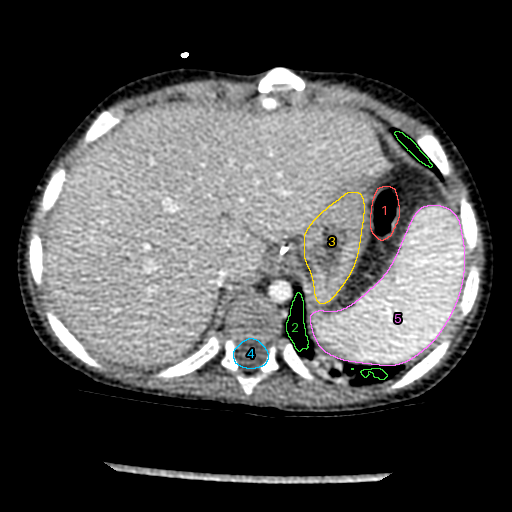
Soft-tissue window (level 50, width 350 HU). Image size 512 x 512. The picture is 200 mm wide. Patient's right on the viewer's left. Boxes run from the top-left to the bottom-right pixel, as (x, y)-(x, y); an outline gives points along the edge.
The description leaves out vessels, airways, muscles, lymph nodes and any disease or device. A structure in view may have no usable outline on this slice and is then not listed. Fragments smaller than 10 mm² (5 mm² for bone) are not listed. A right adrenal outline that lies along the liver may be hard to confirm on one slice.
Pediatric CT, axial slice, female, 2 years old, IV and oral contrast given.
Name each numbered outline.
1: small intestine
2: left lung
3: stomach
4: spinal canal
5: spleen
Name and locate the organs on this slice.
Spinal canal at (233, 338)-(268, 368). Left lung at (286, 292)-(308, 351); (360, 368)-(387, 379); outline (395, 131) (402, 132) (410, 138) (428, 158) (432, 166) (429, 167) (425, 165) (407, 150) (397, 139) (394, 134); about 2.3 cm² on this slice. The esophagus is at (274, 239)-(294, 259). Liver: outline (174, 102) (254, 112) (328, 105) (351, 107) (364, 115) (389, 164) (376, 176) (343, 188) (312, 215) (300, 231) (271, 240) (259, 274) (230, 280) (220, 288) (204, 329) (184, 355) (159, 367) (129, 366) (108, 360) (86, 347) (55, 310) (45, 279) (44, 235) (66, 179) (82, 155) (128, 116) (152, 106); about 86.8 cm² on this slice. Spleen at outline (427, 205) (446, 207) (456, 215) (464, 245) (460, 292) (439, 334) (417, 355) (395, 365) (348, 361) (325, 352) (313, 335) (310, 315) (318, 310) (345, 308) (371, 288) (392, 263) (415, 213); about 20.9 cm² on this slice. The stomach is at outline (347, 192) (360, 193) (364, 203) (357, 257) (349, 276) (336, 294) (329, 301) (319, 303) (304, 258) (304, 234) (323, 210); about 7.0 cm² on this slice. Small intestine: (370, 186)-(399, 240); about 2.0 cm² on this slice. Skeleton at (29, 236)-(42, 282); (43, 170)-(65, 209); outline (49, 314) (54, 316) (75, 338) (85, 353) (97, 364) (96, 365) (90, 365) (78, 357) (60, 340) (51, 326) (48, 315); (86, 112)-(118, 140); outline (212, 337) (214, 337) (218, 341) (218, 349) (210, 358) (203, 362) (201, 365) (192, 371) (182, 375) (165, 376) (163, 374) (168, 369) (199, 351); (222, 341)-(237, 370); (238, 377)-(259, 393); (261, 348)-(277, 372); (263, 99)-(275, 108); (284, 344)-(309, 377); outline (444, 342) (447, 343) (445, 352) (434, 365) (409, 383) (400, 387) (393, 387) (413, 367); (418, 135)-(449, 173); (460, 200)-(476, 247); (460, 268)-(478, 313). Outer skin contour at outline (176, 68) (223, 72) (299, 68) (359, 74) (401, 90) (439, 123) (465, 161) (483, 201) (493, 244) (493, 279) (485, 314) (475, 337) (457, 364) (436, 385) (412, 399) (377, 409) (310, 417) (116, 389) (82, 375) (44, 346) (26, 314) (16, 267) (18, 238) (32, 193) (56, 151) (99, 102) (133, 80).